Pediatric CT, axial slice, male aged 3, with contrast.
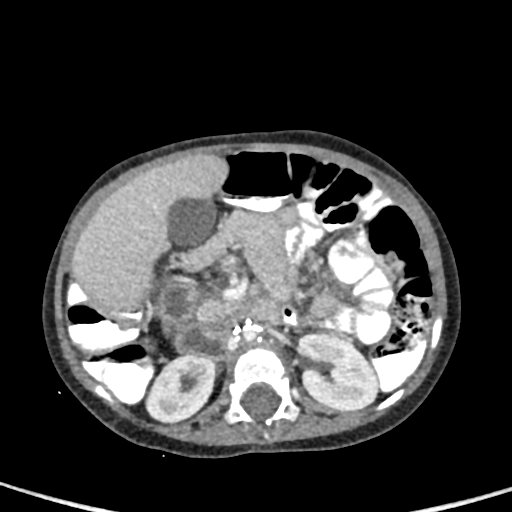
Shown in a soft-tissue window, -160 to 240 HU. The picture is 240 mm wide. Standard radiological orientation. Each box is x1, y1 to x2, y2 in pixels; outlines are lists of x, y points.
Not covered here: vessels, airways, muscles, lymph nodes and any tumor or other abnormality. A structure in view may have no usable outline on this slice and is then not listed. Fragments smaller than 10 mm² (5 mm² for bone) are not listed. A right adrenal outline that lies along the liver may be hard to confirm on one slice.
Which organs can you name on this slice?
Spinal canal, liver, gallbladder, pancreas, duodenum, small intestine, large intestine, right kidney and left kidney.
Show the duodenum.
At x1=174 y1=323 x2=229 y2=360; x1=240 y1=300 x2=280 y2=322; 4.8 cm².
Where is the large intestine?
Outline [70, 278, 106, 308, 143, 310, 141, 329, 145, 335, 153, 337, 156, 354, 151, 381, 139, 402, 120, 402, 82, 367, 83, 355, 70, 342, 64, 324, 65, 296]; outline [246, 148, 282, 149, 330, 158, 365, 174, 374, 186, 366, 195, 328, 209, 319, 216, 313, 211, 310, 199, 293, 202, 271, 213, 230, 207, 218, 198, 218, 188, 226, 170, 223, 154]; outline [390, 204, 400, 205, 419, 231, 435, 284, 435, 302, 429, 340, 419, 366, 400, 387, 383, 392, 368, 350, 391, 330, 393, 317, 390, 307, 395, 287, 372, 254, 366, 225, 382, 207]; 50.6 cm².
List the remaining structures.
Spinal canal: x1=241 y1=383 x2=279 y2=419
Liver: outline [201, 154, 219, 156, 223, 161, 223, 174, 210, 197, 182, 194, 166, 205, 163, 231, 169, 248, 153, 260, 142, 304, 122, 309, 97, 299, 78, 281, 72, 270, 76, 244, 95, 210, 109, 194, 125, 183, 168, 162]; 25.2 cm²
Gallbladder: x1=165 y1=196 x2=215 y2=246; 4.6 cm²
Pancreas: x1=197 y1=302 x2=235 y2=321; 1.4 cm²
Small intestine: x1=157 y1=283 x2=196 y2=338; outline [377, 186, 392, 201, 382, 205, 365, 222, 364, 234, 374, 261, 393, 286, 393, 294, 388, 306, 389, 328, 376, 343, 362, 343, 346, 331, 299, 329, 284, 323, 278, 304, 250, 269, 244, 258, 243, 246, 238, 241, 210, 265, 190, 273, 182, 270, 184, 254, 207, 242, 235, 211, 268, 216, 298, 202, 308, 201, 313, 215, 320, 218, 335, 208, 368, 196]; 41.7 cm²
Right kidney: outline [183, 356, 200, 356, 213, 362, 215, 371, 211, 393, 207, 401, 187, 418, 176, 422, 159, 421, 149, 414, 145, 404, 146, 397, 160, 371, 171, 361]; 7.7 cm²
Left kidney: outline [315, 333, 330, 334, 347, 340, 364, 357, 377, 381, 377, 392, 372, 403, 361, 409, 341, 411, 320, 403, 308, 393, 302, 383, 302, 372, 314, 369, 327, 379, 333, 367, 331, 363, 314, 360, 300, 347, 299, 340, 302, 336]; 9.5 cm²
Bones: x1=95 y1=386 x2=111 y2=400; outline [257, 348, 273, 352, 283, 367, 284, 372, 281, 377, 288, 379, 290, 399, 297, 409, 296, 415, 292, 419, 273, 419, 268, 425, 266, 423, 266, 420, 270, 419, 277, 411, 282, 402, 282, 397, 269, 383, 264, 381, 251, 383, 241, 393, 239, 398, 238, 402, 249, 416, 250, 421, 239, 420, 231, 422, 227, 417, 232, 402, 229, 387, 235, 382, 234, 371, 236, 364, 242, 355]; x1=378 y1=390 x2=403 y2=409; x1=432 y1=319 x2=441 y2=346
Skin surface: outline [284, 130, 323, 132, 369, 150, 404, 176, 429, 205, 448, 239, 459, 282, 459, 328, 449, 359, 431, 391, 410, 415, 384, 433, 346, 447, 197, 459, 157, 451, 129, 441, 104, 425, 75, 397, 60, 377, 48, 351, 42, 317, 43, 293, 50, 261, 62, 230, 91, 184, 126, 158, 191, 138]